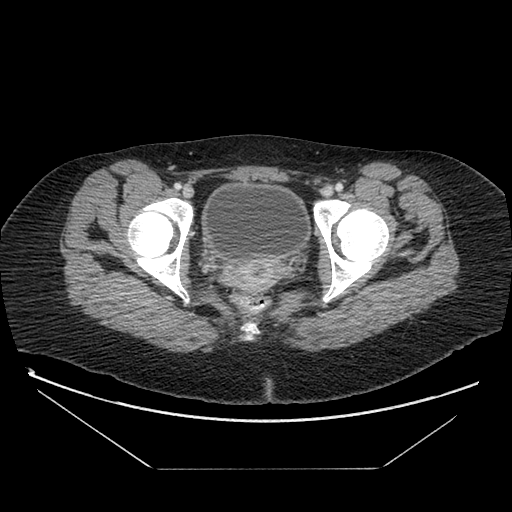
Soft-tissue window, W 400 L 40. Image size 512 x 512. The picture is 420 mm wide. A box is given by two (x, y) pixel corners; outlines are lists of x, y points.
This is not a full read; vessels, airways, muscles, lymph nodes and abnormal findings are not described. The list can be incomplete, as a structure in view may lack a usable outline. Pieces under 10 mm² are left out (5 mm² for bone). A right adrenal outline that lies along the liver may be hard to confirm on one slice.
Axial CT image, 13-year-old female, IV and oral contrast given.
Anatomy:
| Structure | Location |
|---|---|
| Right femoral head | outline (146, 212) (153, 212) (163, 216) (169, 222) (172, 228) (166, 250) (155, 256) (148, 256) (138, 253) (132, 248) (128, 239) (128, 228) (130, 223) (135, 217) |
| Urinary bladder | outline (228, 183) (278, 185) (295, 193) (302, 200) (309, 219) (310, 235) (306, 245) (282, 259) (260, 263) (233, 262) (211, 253) (203, 239) (202, 213) (210, 195) |
| Uterus and cervix | outline (278, 261) (283, 262) (289, 268) (289, 273) (285, 278) (278, 281) (263, 292) (249, 291) (220, 283) (219, 273) (226, 263) (252, 265) |
| Rectum | outline (236, 292) (244, 292) (261, 296) (267, 296) (271, 300) (271, 305) (269, 309) (260, 316) (244, 316) (236, 311) (229, 302) (229, 296) |
| Left femoral head | outline (361, 210) (377, 215) (384, 222) (388, 232) (387, 242) (383, 252) (377, 257) (367, 261) (357, 261) (346, 256) (341, 249) (341, 240) (337, 233) (340, 222) (347, 215) |
| Other bones | outline (169, 198) (177, 198) (184, 201) (192, 209) (191, 222) (180, 255) (179, 269) (180, 282) (189, 295) (189, 303) (186, 305) (184, 305) (184, 300) (180, 295) (147, 272) (137, 261) (139, 257) (143, 256) (155, 257) (161, 254) (169, 255) (177, 247) (180, 240) (178, 222) (160, 211) (158, 213) (144, 209) (152, 203); (245, 325)-(256, 332); outline (326, 200) (339, 200) (347, 202) (350, 205) (347, 211) (334, 222) (330, 228) (331, 246) (335, 253) (344, 260) (348, 258) (357, 262) (370, 261) (372, 263) (371, 267) (363, 275) (354, 280) (341, 293) (324, 301) (323, 298) (331, 285) (332, 268) (326, 243) (314, 218) (314, 206) (318, 202) |
| Skin surface | outline (235, 134) (284, 136) (374, 150) (426, 150) (455, 158) (485, 176) (501, 191) (510, 222) (510, 290) (498, 329) (403, 381) (369, 393) (309, 405) (274, 403) (239, 407) (173, 397) (49, 357) (24, 353) (14, 338) (2, 295) (0, 239) (1, 227) (29, 190) (54, 168) (83, 156) (143, 144) (185, 142) |